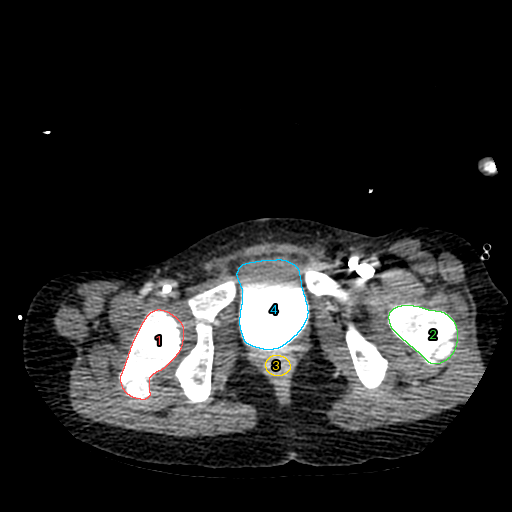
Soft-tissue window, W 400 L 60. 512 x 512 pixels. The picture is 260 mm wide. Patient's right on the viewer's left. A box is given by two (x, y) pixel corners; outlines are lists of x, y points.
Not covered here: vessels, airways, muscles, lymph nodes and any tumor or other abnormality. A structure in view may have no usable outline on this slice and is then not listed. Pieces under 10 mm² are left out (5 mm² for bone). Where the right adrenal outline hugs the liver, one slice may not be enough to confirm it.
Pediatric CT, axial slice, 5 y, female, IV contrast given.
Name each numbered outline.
1: right proximal femur
2: left proximal femur
3: rectum
4: urinary bladder
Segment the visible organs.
| Structure | Location |
|---|---|
| Urinary bladder | outline (276, 259) (286, 260) (298, 268) (308, 313) (301, 329) (289, 341) (278, 348) (263, 349) (252, 346) (243, 339) (239, 325) (242, 289) (236, 273) (242, 264) |
| Rectum | outline (272, 355) (280, 355) (285, 357) (289, 361) (290, 369) (282, 375) (273, 375) (269, 373) (266, 370) (265, 362) |
| Uterus and cervix | (265, 348)-(291, 354) |
| Right proximal femur | outline (157, 309) (169, 312) (181, 322) (183, 326) (182, 345) (176, 356) (149, 378) (150, 395) (145, 399) (135, 398) (122, 388) (120, 375) (142, 322) (150, 312) |
| Left proximal femur | outline (401, 305) (413, 305) (441, 311) (454, 321) (457, 329) (457, 342) (450, 357) (440, 363) (430, 363) (391, 328) (388, 319) (389, 312) |
| Other bones | outline (227, 281) (234, 284) (235, 293) (232, 300) (215, 315) (215, 322) (206, 320) (203, 322) (211, 327) (214, 347) (210, 393) (204, 401) (193, 402) (184, 393) (184, 389) (175, 374) (180, 363) (197, 343) (197, 318) (188, 302) (199, 294); outline (308, 268) (314, 270) (316, 269) (317, 272) (325, 274) (335, 282) (338, 285) (338, 288) (346, 294) (345, 298) (344, 299) (331, 294) (322, 294) (318, 296) (310, 291) (307, 286) (305, 277); outline (350, 330) (356, 331) (387, 361) (384, 377) (373, 389) (366, 387) (356, 374) (353, 360) (346, 341) (346, 335) |
| Outer skin contour | outline (256, 218) (303, 218) (363, 234) (383, 234) (402, 228) (434, 228) (462, 238) (481, 255) (505, 301) (503, 318) (485, 368) (473, 390) (451, 420) (424, 447) (404, 457) (346, 467) (311, 467) (291, 463) (259, 469) (205, 469) (156, 465) (113, 455) (89, 445) (79, 439) (52, 410) (28, 370) (22, 347) (26, 313) (45, 284) (73, 272) (120, 271) (152, 264) (217, 230) |